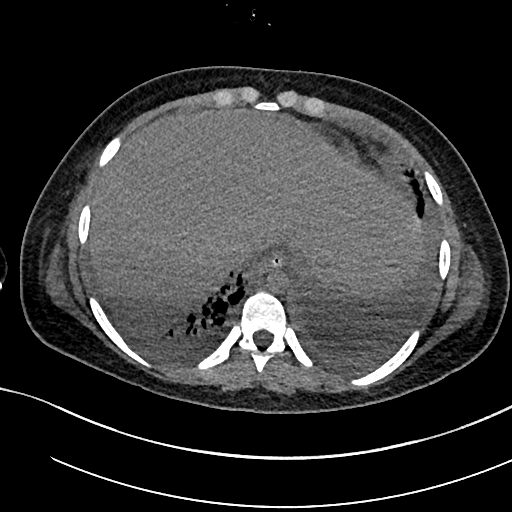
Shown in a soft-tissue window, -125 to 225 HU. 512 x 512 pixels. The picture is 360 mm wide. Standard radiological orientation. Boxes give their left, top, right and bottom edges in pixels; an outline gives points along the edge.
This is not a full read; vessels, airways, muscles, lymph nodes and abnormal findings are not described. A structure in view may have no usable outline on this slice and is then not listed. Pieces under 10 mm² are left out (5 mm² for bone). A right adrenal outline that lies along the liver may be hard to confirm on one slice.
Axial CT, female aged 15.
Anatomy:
[{"structure": "liver", "location": ["outline (214, 111) (275, 111) (285, 114) (327, 148) (402, 194) (415, 213) (421, 235) (421, 263) (415, 276) (408, 281) (407, 268) (385, 253) (338, 252) (309, 262) (295, 243) (266, 243) (232, 267) (209, 293) (169, 325) (152, 356) (143, 356) (132, 349) (108, 311) (95, 274) (91, 222) (98, 184) (110, 162) (143, 128) (173, 116)"], "area": "228.4 cm²"},
{"structure": "right lung", "location": ["left=230, top=292, right=241, bottom=302"]},
{"structure": "spinal canal", "location": ["left=253, top=330, right=273, bottom=347"]},
{"structure": "esophagus", "location": ["left=268, top=252, right=285, bottom=270"], "area": "1.4 cm²"},
{"structure": "spleen", "location": ["outline (364, 253) (387, 256) (398, 262) (406, 273) (404, 287) (384, 297) (347, 299) (328, 291) (317, 280) (311, 267) (316, 261) (328, 256)"], "area": "17.6 cm²"},
{"structure": "bones", "location": ["left=78, top=206, right=90, bottom=242", "outline (91, 299) (93, 299) (101, 308) (107, 320) (127, 347) (141, 358) (147, 364) (146, 365) (126, 353) (105, 332) (92, 311) (90, 304)", "outline (115, 139) (117, 139) (119, 142) (117, 151) (104, 164) (101, 165) (100, 158) (104, 150) (109, 143)", "outline (258, 293) (272, 296) (281, 305) (285, 320) (284, 325) (293, 331) (311, 365) (305, 365) (296, 357) (287, 339) (283, 336) (283, 349) (271, 352) (261, 371) (258, 371) (252, 351) (243, 348) (239, 343) (244, 337) (241, 330) (229, 348) (225, 359) (207, 368) (200, 368) (199, 364) (221, 345) (235, 326) (242, 328) (244, 305) (249, 298) with a hole (260, 327) (265, 327) (274, 334) (272, 344) (262, 353) (256, 349) (251, 335)", "left=212, top=91, right=232, bottom=107", "left=240, top=88, right=257, bottom=102", "left=256, top=103, right=277, bottom=109", "left=278, top=92, right=295, bottom=107", "left=306, top=98, right=326, bottom=117", "outline (415, 332) (417, 332) (418, 334) (415, 345) (407, 357) (396, 368) (383, 377) (368, 384) (358, 385) (352, 382) (354, 380) (358, 380) (370, 374) (381, 367) (399, 351)", "outline (426, 173) (428, 173) (434, 179) (440, 189) (442, 196) (440, 203) (434, 198) (428, 187) (426, 181)", "left=439, top=241, right=450, bottom=277"]},
{"structure": "skin surface", "location": ["left=1, top=253, right=7, bottom=282", "outline (202, 66) (301, 70) (356, 80) (414, 108) (455, 147) (483, 195) (510, 260) (510, 302) (497, 332) (470, 363) (426, 387) (382, 403) (323, 413) (268, 415) (214, 409) (151, 393) (58, 352) (34, 334) (20, 301) (18, 259) (28, 219) (52, 173) (88, 125) (123, 94) (157, 76)"]}]